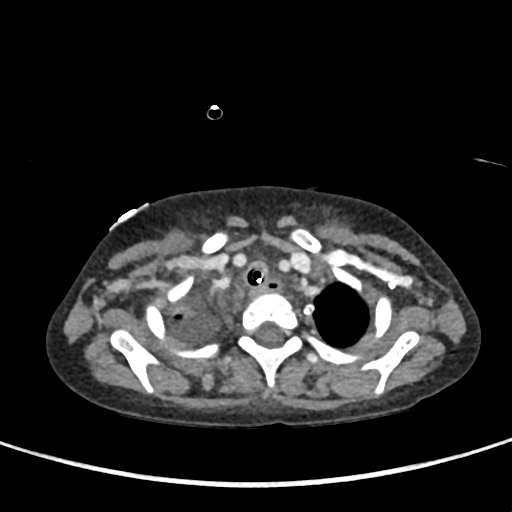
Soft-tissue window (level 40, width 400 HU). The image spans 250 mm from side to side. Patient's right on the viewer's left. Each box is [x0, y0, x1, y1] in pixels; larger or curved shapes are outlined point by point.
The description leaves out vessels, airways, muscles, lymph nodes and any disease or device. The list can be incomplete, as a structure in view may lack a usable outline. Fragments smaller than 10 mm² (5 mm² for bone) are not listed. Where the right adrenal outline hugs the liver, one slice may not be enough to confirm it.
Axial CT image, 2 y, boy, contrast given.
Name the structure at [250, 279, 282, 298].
Esophagus.
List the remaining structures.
Spinal canal: [256, 324, 284, 346]
Left lung: outline 334,283 340,283 352,289 365,304 368,313 368,322 363,333 355,342 344,347 327,342 318,330 314,318 315,299
Skeleton: outline 119,330 127,332 156,360 156,363 147,363 145,366 147,380 152,389 150,392 145,388 139,378 134,373 126,357 112,345 110,339 112,335; [147, 306, 163, 338]; [168, 277, 192, 300]; [179, 345, 217, 357]; [203, 234, 225, 253]; outline 243,336 250,338 257,345 266,349 281,348 288,340 293,337 297,337 300,340 301,345 298,349 285,357 278,364 274,371 273,384 270,386 266,378 266,373 261,364 239,344 239,341; [243, 294, 296, 329]; [292, 230, 320, 252]; outline 309,338 314,338 335,350 350,356 354,356 355,359 343,363 334,363 325,359 320,355 316,348 308,339; [333, 267, 361, 289]; outline 406,332 414,332 418,336 418,340 415,345 402,356 399,362 391,370 385,380 383,389 379,393 377,393 376,388 381,378 380,371 376,368 362,368 367,363 378,360 383,357 393,347 399,337; [375, 298, 390, 336]
Outer skin contour: outline 236,186 324,190 371,202 404,220 448,266 473,308 479,324 479,347 471,366 448,387 405,411 315,427 275,424 253,429 214,429 156,423 111,413 73,391 50,362 46,333 54,311 104,235 142,214 162,198